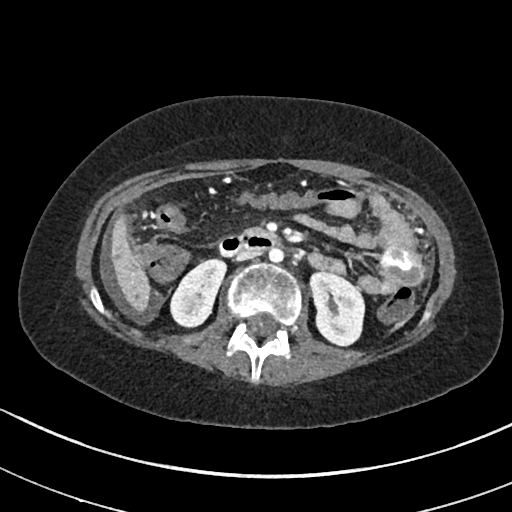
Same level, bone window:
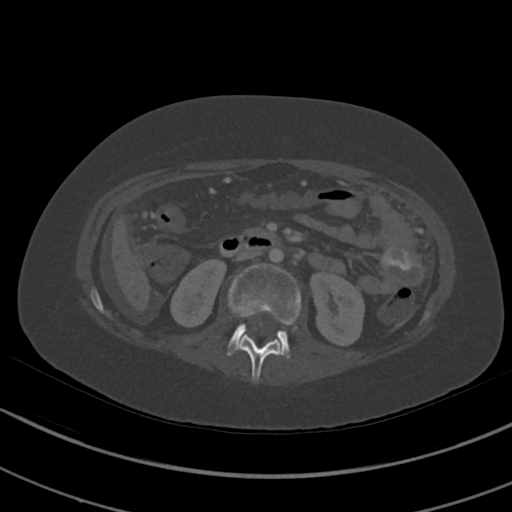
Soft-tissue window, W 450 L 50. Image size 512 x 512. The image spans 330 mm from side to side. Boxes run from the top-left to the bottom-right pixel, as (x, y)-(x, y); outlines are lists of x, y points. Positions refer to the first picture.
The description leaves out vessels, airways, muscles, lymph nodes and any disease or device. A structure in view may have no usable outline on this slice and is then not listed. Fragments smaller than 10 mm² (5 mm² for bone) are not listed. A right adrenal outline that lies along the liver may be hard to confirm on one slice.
Transverse CT slice, female aged 11, contrast given.
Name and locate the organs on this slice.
| Label | Position |
|---|---|
| Liver | outline (123, 215) (126, 217) (129, 249) (149, 282) (149, 298) (147, 306) (142, 312) (134, 309) (124, 296) (112, 263) (113, 231) (116, 223) |
| Large bowel | (143, 243)-(189, 282); (155, 203)-(186, 233); (236, 187)-(365, 210); (377, 286)-(415, 325) |
| Right kidney | outline (210, 259) (221, 260) (226, 265) (224, 277) (206, 319) (196, 327) (185, 327) (177, 323) (171, 315) (170, 301) (172, 295) (182, 278) (190, 270) |
| Duodenum | (219, 226)-(275, 257) |
| Vertebral canal | (250, 315)-(276, 336) |
| Small bowel | outline (370, 192) (377, 192) (393, 209) (399, 211) (417, 240) (417, 251) (423, 264) (423, 276) (417, 285) (402, 284) (384, 294) (365, 291) (357, 280) (361, 276) (370, 275) (381, 281) (384, 279) (379, 264) (383, 249) (379, 244) (368, 249) (346, 243) (292, 219) (294, 214) (303, 213) (328, 226) (350, 225) (356, 235) (369, 232) (376, 236) (381, 229) (381, 220) (370, 209); (306, 252)-(345, 274); (324, 202)-(362, 218) |
| Left kidney | outline (316, 272) (325, 272) (342, 277) (360, 293) (364, 300) (360, 335) (348, 345) (342, 346) (332, 343) (322, 335) (316, 325) (317, 308) (310, 284) (310, 278) |
| Bone | (91, 291)-(103, 310); outline (259, 262) (276, 264) (297, 282) (301, 306) (292, 323) (285, 324) (268, 311) (258, 311) (251, 315) (242, 316) (235, 313) (230, 307) (228, 292) (232, 283) (240, 272); outline (241, 324) (245, 326) (245, 332) (258, 347) (261, 347) (273, 340) (276, 337) (277, 332) (280, 330) (283, 330) (287, 335) (289, 354) (287, 356) (274, 354) (266, 356) (261, 365) (259, 375) (255, 379) (252, 376) (252, 363) (250, 357) (245, 351) (238, 349) (231, 354) (228, 353) (228, 345) (230, 339) (236, 328); (423, 312)-(429, 320) |
| Body surface (skin) | outline (212, 96) (311, 98) (368, 108) (417, 130) (447, 157) (467, 186) (481, 215) (495, 256) (501, 288) (503, 326) (499, 346) (492, 360) (476, 377) (424, 403) (355, 423) (309, 429) (240, 429) (176, 421) (134, 409) (60, 371) (36, 350) (20, 321) (18, 286) (32, 234) (56, 191) (98, 145) (132, 120) (164, 106) |